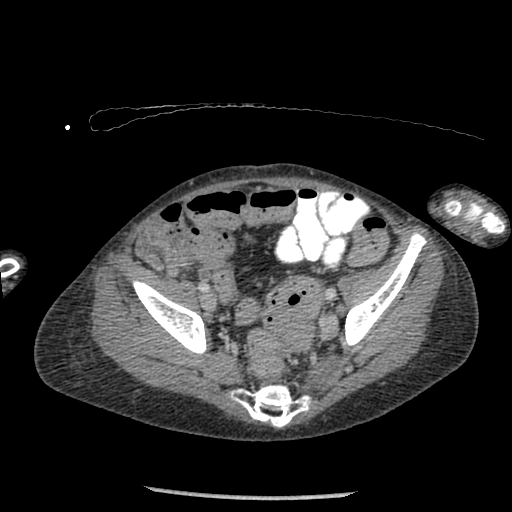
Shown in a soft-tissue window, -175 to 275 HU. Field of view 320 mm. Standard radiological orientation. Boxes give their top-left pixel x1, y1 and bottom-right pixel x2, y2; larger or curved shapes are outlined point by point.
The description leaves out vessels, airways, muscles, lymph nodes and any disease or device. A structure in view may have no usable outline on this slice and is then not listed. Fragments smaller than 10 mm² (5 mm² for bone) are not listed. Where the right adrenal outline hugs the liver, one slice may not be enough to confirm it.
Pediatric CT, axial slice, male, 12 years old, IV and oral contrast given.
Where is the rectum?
At x1=248 y1=327 x2=313 y2=379.
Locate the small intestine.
Outline [152, 214, 156, 215, 165, 231, 171, 254, 177, 264, 178, 273, 175, 276, 172, 276, 167, 272, 164, 257, 154, 251, 149, 246, 147, 234, 140, 227, 141, 224]; outline [301, 187, 352, 192, 372, 209, 360, 215, 348, 230, 349, 246, 336, 271, 324, 268, 318, 261, 279, 263, 273, 255, 279, 233, 294, 219, 298, 202, 296, 190].
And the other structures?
Large intestine: outline [140, 233, 142, 233, 145, 236, 147, 248, 151, 252, 159, 256, 163, 262, 162, 270, 160, 271, 154, 269, 143, 259, 134, 254, 134, 243]; outline [288, 188, 296, 193, 291, 218, 285, 223, 242, 224, 233, 234, 235, 251, 227, 261, 232, 264, 239, 292, 245, 298, 254, 297, 262, 307, 267, 294, 287, 277, 309, 274, 319, 278, 324, 286, 321, 311, 313, 329, 305, 326, 270, 329, 261, 320, 238, 325, 234, 307, 222, 305, 212, 283, 201, 279, 198, 271, 202, 263, 199, 260, 185, 263, 176, 258, 159, 211, 172, 202, 209, 191, 239, 189, 249, 194, 254, 190]; x1=346 y1=214 x2=389 y2=267
Skeleton: x1=1 y1=258 x2=19 y2=276; outline [135, 281, 143, 282, 172, 302, 195, 312, 201, 318, 206, 340, 206, 348, 203, 352, 196, 353, 189, 350, 157, 322, 138, 297, 133, 284]; x1=232 y1=386 x2=308 y2=426; outline [414, 234, 419, 234, 425, 240, 425, 243, 418, 252, 401, 288, 365, 335, 355, 344, 349, 345, 345, 342, 345, 322, 348, 312, 354, 306, 372, 296, 387, 281, 403, 257]; x1=446 y1=201 x2=461 y2=215; x1=467 y1=204 x2=481 y2=219; x1=482 y1=212 x2=503 y2=232
Outer skin contour: x1=0 y1=249 x2=25 y2=287; outline [274, 163, 299, 164, 329, 172, 418, 216, 425, 213, 434, 192, 449, 184, 461, 184, 477, 190, 506, 213, 510, 219, 510, 236, 502, 243, 492, 247, 464, 241, 457, 244, 475, 289, 478, 325, 471, 351, 455, 370, 375, 419, 325, 435, 283, 441, 227, 440, 156, 427, 69, 397, 41, 378, 35, 364, 34, 346, 44, 316, 118, 231, 149, 204, 190, 178, 229, 166]